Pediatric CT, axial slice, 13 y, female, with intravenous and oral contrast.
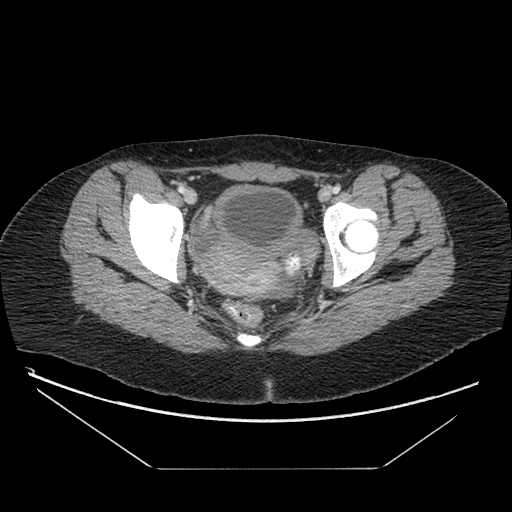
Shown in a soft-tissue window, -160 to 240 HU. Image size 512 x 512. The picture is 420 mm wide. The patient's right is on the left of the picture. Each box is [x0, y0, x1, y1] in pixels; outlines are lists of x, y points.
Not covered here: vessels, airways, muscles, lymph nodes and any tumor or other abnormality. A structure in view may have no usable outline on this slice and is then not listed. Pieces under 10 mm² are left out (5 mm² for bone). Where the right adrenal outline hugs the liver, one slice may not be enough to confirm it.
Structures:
| Structure | Location |
|---|---|
| Gonads | [190, 217, 219, 253]; outline 301,228 313,231 317,236 318,249 314,259 309,262 306,262 296,254 291,253 287,255 282,261 279,261 278,259 280,256 290,245 296,233; area 10.6 cm² |
| Uterus with cervix | outline 214,245 229,246 279,264 284,275 281,291 270,297 249,297 225,295 215,290 203,279 199,271 200,258; area 23.0 cm² |
| Bladder | outline 239,184 285,190 300,206 303,214 301,224 277,256 262,257 252,253 231,243 218,232 212,217 214,203 225,190; area 34.0 cm² |
| Rectum | [222, 300, 263, 330]; area 6.2 cm² |
| Large bowel | [285, 256, 299, 275]; area 1.6 cm² |
| Head of the left femur | [347, 221, 377, 251]; area 4.9 cm² |
| Remaining bones | outline 136,194 152,204 166,203 174,206 181,214 183,228 176,260 176,281 154,273 136,255 129,230 130,203; [238, 334, 259, 345]; outline 338,202 343,202 356,208 368,208 375,214 374,219 356,221 345,233 341,231 338,234 340,243 348,251 364,252 370,250 375,254 375,257 366,270 337,286 333,281 333,261 324,230 324,216 328,208 |
| Body surface (skin) | outline 242,134 289,136 434,158 466,170 491,187 505,204 511,239 510,290 498,328 400,381 342,399 306,405 264,403 251,407 227,407 196,403 131,387 99,371 49,355 26,353 18,346 1,291 0,239 14,215 42,185 65,170 130,144 |